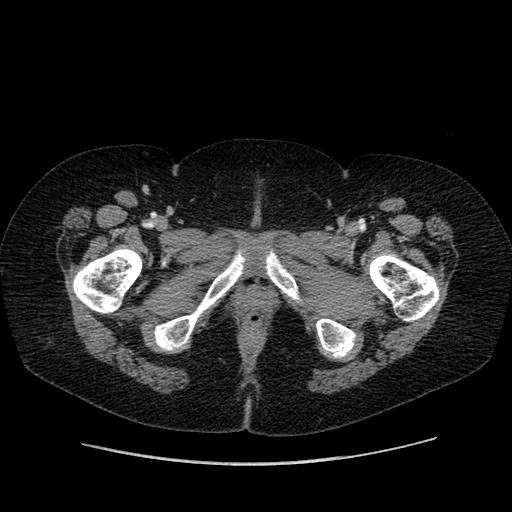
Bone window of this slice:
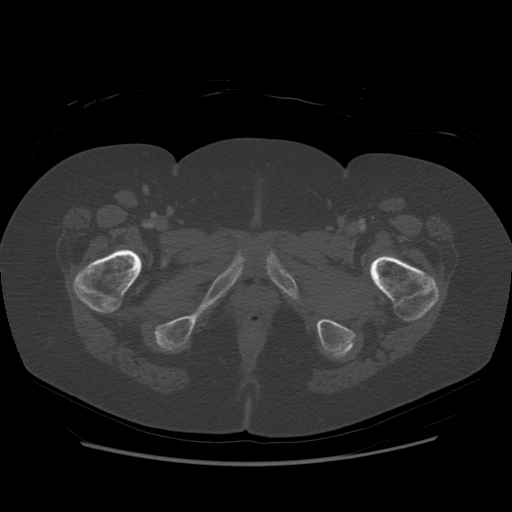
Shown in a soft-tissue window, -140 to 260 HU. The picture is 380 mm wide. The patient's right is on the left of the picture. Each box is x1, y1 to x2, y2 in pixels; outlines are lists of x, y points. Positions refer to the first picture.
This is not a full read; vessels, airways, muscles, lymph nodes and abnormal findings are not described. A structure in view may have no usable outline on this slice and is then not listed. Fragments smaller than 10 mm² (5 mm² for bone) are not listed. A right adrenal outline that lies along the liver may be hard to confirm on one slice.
CT, axial slice, 13-year-old girl, IV and oral contrast given.
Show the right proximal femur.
Outline [121, 249, 129, 249, 136, 253, 141, 260, 141, 269, 124, 293, 120, 306, 112, 312, 100, 313, 78, 297, 74, 290, 74, 281, 78, 273, 89, 263].
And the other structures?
Rectum: outline [254, 283, 262, 284, 272, 290, 275, 296, 276, 307, 273, 318, 266, 327, 257, 332, 250, 332, 242, 327, 234, 317, 232, 304, 236, 293, 241, 288]
Left proximal femur: outline [381, 256, 391, 256, 401, 260, 433, 277, 438, 291, 438, 299, 421, 317, 407, 321, 397, 316, 391, 300, 373, 282, 370, 276, 370, 265]
Other bones: outline [238, 254, 243, 258, 240, 263, 242, 266, 241, 273, 213, 303, 199, 314, 187, 339, 180, 345, 173, 346, 171, 349, 161, 347, 156, 342, 154, 333, 156, 327, 176, 318, 191, 315, 195, 312, 215, 279, 230, 266]; outline [270, 253, 272, 253, 275, 256, 280, 266, 294, 280, 297, 298, 293, 298, 290, 295, 288, 295, 272, 280, 268, 274, 268, 269, 266, 266, 267, 258]; outline [321, 319, 330, 319, 351, 330, 354, 333, 355, 335, 352, 339, 353, 345, 344, 355, 335, 356, 333, 351, 325, 349, 322, 345, 316, 327, 317, 322]
Skin surface: outline [241, 138, 303, 144, 344, 167, 346, 163, 369, 154, 404, 156, 446, 168, 468, 182, 487, 202, 511, 241, 509, 297, 497, 338, 485, 363, 458, 381, 351, 425, 288, 437, 266, 437, 245, 432, 194, 433, 149, 427, 105, 411, 31, 372, 18, 349, 2, 297, 0, 241, 18, 205, 37, 181, 67, 158, 95, 148, 142, 144, 155, 146, 181, 158, 210, 144]